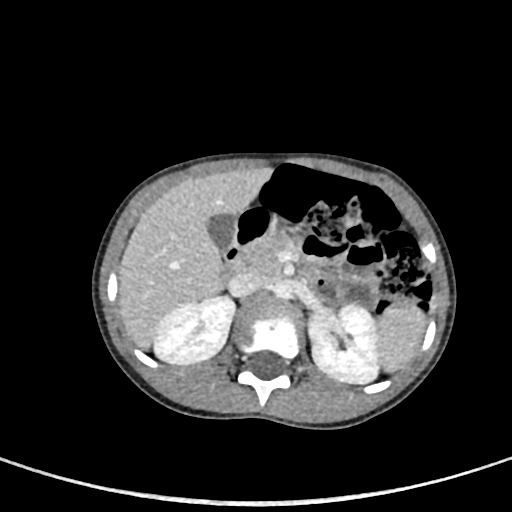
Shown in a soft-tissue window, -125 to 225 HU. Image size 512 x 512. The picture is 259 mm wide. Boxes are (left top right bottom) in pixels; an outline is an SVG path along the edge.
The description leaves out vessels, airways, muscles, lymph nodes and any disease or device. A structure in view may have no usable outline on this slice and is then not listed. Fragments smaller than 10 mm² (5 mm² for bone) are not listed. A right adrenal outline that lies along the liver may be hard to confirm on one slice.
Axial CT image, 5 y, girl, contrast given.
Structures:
Liver: outline M264 167L273 168L241 209L214 211L204 220L205 234L219 259L222 290L198 299L178 301L168 307L155 321L149 350L139 348L122 324L118 300L122 257L142 213L162 194L185 180Z
Right kidney: outline M223 294L232 299L236 309L225 344L216 354L203 361L183 365L164 362L155 355L154 331L159 319L167 311L183 302H200L205 298Z
Gallbladder: (206 212 236 251)
Duodenum: outline M254 205L262 206L271 213L272 228L269 236L251 252L246 268L241 269L226 281H223L221 278L223 272L221 254L231 248L236 240L237 219L240 212Z
Vertebral canal: (247 350 285 379)
Pancreas: (250 239 287 275)
Large bowel: outline M283 162L369 182L388 194L411 228L427 266L432 284L428 318L420 307L411 304L393 305L379 314L374 312L377 302L375 272L385 259L380 241L330 244L253 199L274 169Z
Small bowel: outline M276 216L330 245L379 242L384 259L373 272L376 292L373 309L356 303L330 306L316 297L297 273L299 257L295 249L285 239L274 235Z
Left kidney: outline M346 305L361 307L373 318L380 365L378 375L368 383H347L334 379L321 371L312 357L307 334L309 314L319 308H330L337 314Z
Spleen: (378 306 424 372)
Bone: (108 276 117 298); (136 351 155 366); outline M243 372H249L263 381H269L279 376H285L288 379L289 384L286 387L274 388L269 393L266 400L262 403L258 397L256 390L251 385L239 381L238 378Z; (250 319 297 357); (366 382 388 393); (423 324 435 348); (424 245 435 260)
Body surface (skin): outline M232 152L323 153L375 164L401 178L430 211L445 240L453 266V324L445 348L431 371L408 396L390 409L361 423L338 429H306L252 418L195 417L174 411L148 396L127 377L112 357L94 312L92 272L100 241L114 212L128 193L152 174L193 158Z